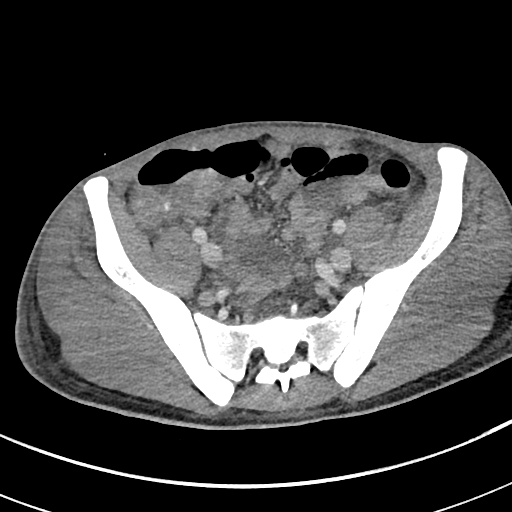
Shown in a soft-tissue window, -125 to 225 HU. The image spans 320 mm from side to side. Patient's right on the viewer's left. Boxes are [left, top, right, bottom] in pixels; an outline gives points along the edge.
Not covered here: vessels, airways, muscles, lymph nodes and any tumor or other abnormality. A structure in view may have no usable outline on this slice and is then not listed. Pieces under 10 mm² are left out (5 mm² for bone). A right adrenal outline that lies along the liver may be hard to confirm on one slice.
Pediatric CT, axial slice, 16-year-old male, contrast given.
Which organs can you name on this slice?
Large intestine and small intestine.
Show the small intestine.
Outline 265,138 284,144 327,148 347,143 362,148 370,153 375,175 386,196 383,198 373,191 366,200 349,203 330,219 323,244 311,261 311,276 306,283 293,279 251,307 235,307 228,303 235,287 224,273 223,248 199,220 185,215 192,203 192,189 179,181 208,170 226,180 251,174 261,165 261,141; 72.8 cm².
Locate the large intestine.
Outline 246,138 256,141 260,147 260,163 255,170 233,178 226,178 211,169 194,171 176,182 189,187 191,191 190,204 180,215 156,227 140,221 131,204 132,192 137,184 135,174 152,155 167,147 213,149 224,142; [376, 156, 414, 192]; 26.9 cm².
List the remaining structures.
Bones: outline 444,147 458,149 466,156 461,217 456,232 411,281 368,363 347,387 334,377 335,360 326,370 309,362 309,372 291,377 285,392 277,378 271,384 256,381 265,366 283,373 299,361 306,362 309,344 300,339 289,358 278,364 268,360 261,346 253,347 243,376 237,381 229,380 233,393 227,403 222,406 214,403 192,381 141,302 111,279 98,260 95,228 84,186 92,178 102,176 108,184 110,214 129,261 144,279 181,300 192,319 194,314 200,313 227,326 240,326 254,325 278,316 286,319 323,318 353,288 361,286 364,289 365,283 374,275 405,263 417,251 427,235 437,206 442,181 438,151
Skin surface: outline 259,120 345,124 404,140 455,144 476,156 510,196 510,360 412,401 373,413 291,427 227,431 165,425 90,407 63,397 37,380 22,363 16,348 17,296 38,235 63,198 90,174 187,132